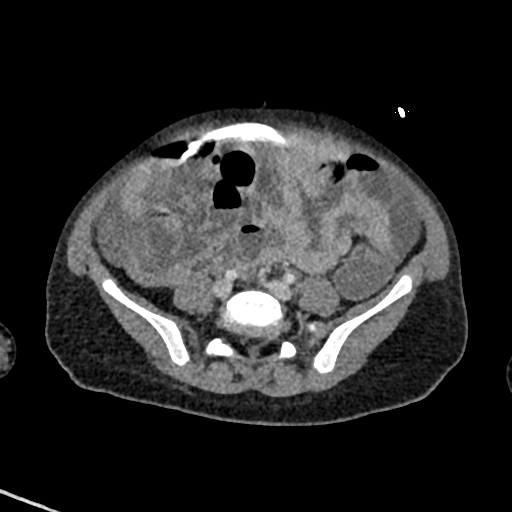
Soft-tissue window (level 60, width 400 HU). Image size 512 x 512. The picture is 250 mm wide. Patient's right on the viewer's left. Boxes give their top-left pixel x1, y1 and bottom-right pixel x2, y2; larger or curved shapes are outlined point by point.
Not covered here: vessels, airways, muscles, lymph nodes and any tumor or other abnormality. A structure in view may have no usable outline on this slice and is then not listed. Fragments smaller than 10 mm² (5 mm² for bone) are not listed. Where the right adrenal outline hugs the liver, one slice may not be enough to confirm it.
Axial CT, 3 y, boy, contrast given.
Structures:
Large bowel at x1=96 y1=183 x2=135 y2=266; outline [364, 241, 394, 250, 397, 260, 390, 277, 379, 289, 367, 297, 350, 299, 342, 295, 337, 289, 334, 283, 334, 274, 349, 258, 353, 248, 359, 242]. Small bowel: outline [233, 124, 265, 124, 300, 130, 336, 140, 375, 157, 408, 185, 417, 200, 421, 227, 416, 241, 401, 258, 392, 247, 375, 243, 362, 235, 353, 235, 349, 249, 324, 273, 309, 273, 292, 263, 279, 261, 266, 264, 247, 277, 228, 269, 215, 274, 195, 275, 167, 287, 138, 283, 125, 270, 138, 231, 122, 199, 125, 175, 145, 154, 170, 140]. Bone: outline [106, 280, 110, 280, 128, 299, 138, 306, 166, 318, 175, 324, 179, 331, 183, 346, 188, 357, 183, 364, 178, 364, 173, 360, 162, 336, 147, 319, 115, 298, 104, 288, 103, 284]; x1=207 y1=339 x2=231 y2=355; x1=226 y1=292 x2=281 y2=325; x1=281 y1=342 x2=295 y2=357; outline [404, 276, 409, 277, 411, 280, 410, 289, 358, 324, 345, 338, 337, 353, 332, 368, 326, 372, 319, 371, 314, 365, 314, 360, 332, 332, 343, 323, 376, 306]. The body surface (skin) is at outline [1, 327, 4, 328, 10, 334, 15, 346, 15, 355, 13, 358, 13, 362, 11, 366, 4, 373, 1, 374, 1, 370, 8, 364, 12, 354, 12, 347, 10, 341, 8, 337, 1, 331]; outline [258, 102, 309, 106, 362, 128, 405, 160, 443, 205, 459, 249, 467, 339, 459, 360, 422, 399, 327, 425, 276, 427, 230, 423, 86, 389, 66, 374, 52, 354, 46, 340, 46, 284, 58, 238, 80, 197, 114, 162, 169, 122, 208, 106].